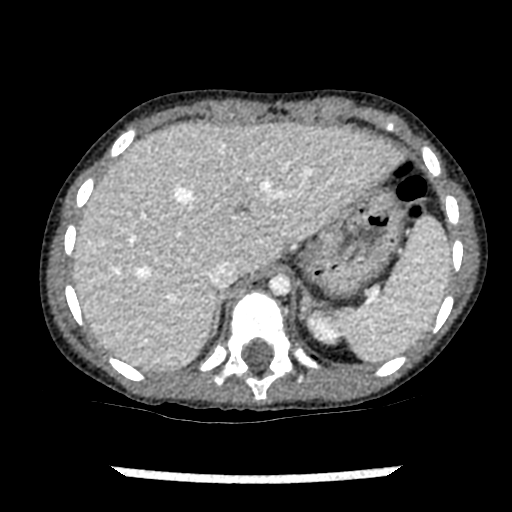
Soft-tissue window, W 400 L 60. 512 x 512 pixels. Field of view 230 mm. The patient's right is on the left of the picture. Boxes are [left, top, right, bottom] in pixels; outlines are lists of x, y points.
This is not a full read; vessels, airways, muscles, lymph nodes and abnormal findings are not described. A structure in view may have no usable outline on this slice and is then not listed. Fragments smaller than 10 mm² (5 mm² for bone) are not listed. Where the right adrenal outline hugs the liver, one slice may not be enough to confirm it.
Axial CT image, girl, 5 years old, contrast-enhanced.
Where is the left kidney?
At [307, 309, 342, 345]; 1.9 cm².
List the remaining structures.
- Liver: outline 190,122 226,126 287,123 348,130 391,145 403,159 324,227 290,245 275,260 246,272 230,259 211,265 207,276 217,291 216,307 205,342 187,365 152,371 115,356 93,333 76,291 76,246 84,212 108,171 153,132; 95.2 cm²
- Right adrenal gland: outline 221,303 217,330 215,334 211,338 209,338 209,335 214,329 216,313
- Spinal canal: [242, 338, 273, 372]
- Stomach: outline 375,186 392,191 401,204 404,228 399,246 388,264 354,294 339,299 323,295 300,272 298,254 312,237; 15.3 cm²
- Left adrenal gland: [299, 284, 330, 321]
- Spleen: outline 424,214 438,220 449,245 449,272 439,309 425,333 407,349 386,359 365,361 354,353 332,313 341,307 364,307 377,298 403,254 415,223; 17.5 cm²
- Large intestine: [391, 159, 428, 222]; 3.2 cm²
- Bones: [64, 225, 76, 254]; [65, 286, 82, 324]; [76, 179, 93, 206]; [109, 358, 143, 380]; [111, 130, 134, 156]; [200, 345, 226, 371]; outline 253,294 275,302 280,310 283,333 289,342 287,356 291,369 270,383 263,399 256,399 251,386 246,381 248,378 262,380 274,373 269,367 274,357 273,345 259,336 242,346 240,356 247,366 243,373 227,375 220,384 214,380 217,376 222,376 231,355 228,341 232,335 231,323 234,308 240,300; [295, 349, 317, 367]; [376, 357, 405, 376]; [422, 147, 440, 175]; [433, 296, 453, 332]; [445, 196, 459, 223]; [452, 240, 462, 270]
- Skin surface: outline 203,89 256,92 340,89 375,94 399,104 416,116 463,171 485,225 487,262 483,282 469,313 449,342 422,370 393,391 364,403 333,409 235,412 146,404 129,399 84,373 65,357 54,342 41,304 39,265 46,223 62,185 94,142 129,111 159,96